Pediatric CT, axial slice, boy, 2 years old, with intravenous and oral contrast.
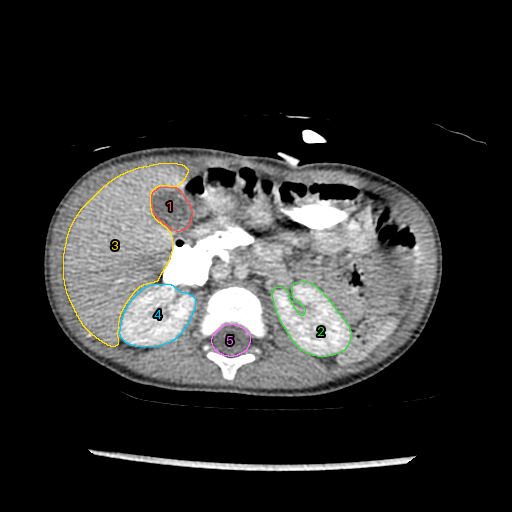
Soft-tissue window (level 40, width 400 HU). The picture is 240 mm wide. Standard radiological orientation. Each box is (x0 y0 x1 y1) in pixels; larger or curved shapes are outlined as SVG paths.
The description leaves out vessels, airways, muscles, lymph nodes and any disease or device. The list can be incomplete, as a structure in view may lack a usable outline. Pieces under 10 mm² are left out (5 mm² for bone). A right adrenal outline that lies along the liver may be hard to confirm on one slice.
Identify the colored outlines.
1: gallbladder
2: left kidney
3: liver
4: right kidney
5: spinal canal
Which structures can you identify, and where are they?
- Spinal canal: (211 323 250 356)
- Liver: outline M158 163H177L188 169L179 185H160L150 194L152 214L171 233V255L158 280L140 286L129 298L119 317L118 344L110 346L82 325L68 298L63 279L66 237L80 209L109 181L135 168Z
- Gallbladder: (151 187 192 231)
- Right kidney: outline M153 284H171L181 292L192 295L196 302L195 308L185 328L172 341L158 346L131 345L125 342L119 334L123 313L131 299L142 288Z
- Left kidney: outline M299 281L310 282L322 291L348 324L351 336L344 350L326 356L312 355L301 350L287 333L276 313L271 291L275 287L285 288L294 307L302 315L305 309L293 299L291 291L292 284Z
- Bones: (202 287 263 335); outline M209 352L217 353L226 358H236L247 353L253 355L254 359L250 362L244 363L239 366L235 370L233 377L231 379H228L224 377L222 369L207 356Z
- Skin surface: outline M164 146L205 148L246 157L268 156L278 162H287L294 169L320 162L346 164L377 173L409 191L431 216L442 256L437 296L415 341L397 359L372 376L337 391L307 397H258L151 387L128 380L86 355L63 331L48 299L44 250L50 222L68 190L91 168L120 154Z